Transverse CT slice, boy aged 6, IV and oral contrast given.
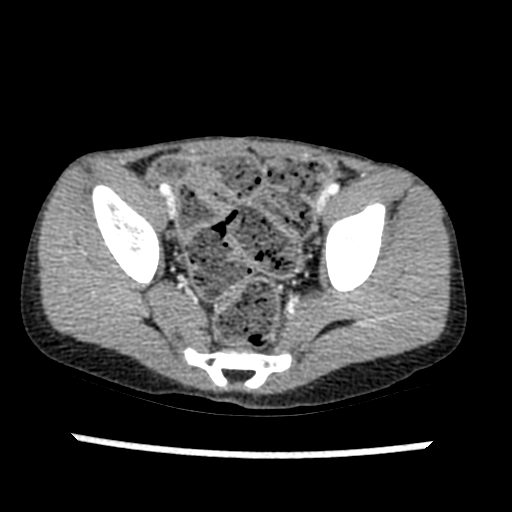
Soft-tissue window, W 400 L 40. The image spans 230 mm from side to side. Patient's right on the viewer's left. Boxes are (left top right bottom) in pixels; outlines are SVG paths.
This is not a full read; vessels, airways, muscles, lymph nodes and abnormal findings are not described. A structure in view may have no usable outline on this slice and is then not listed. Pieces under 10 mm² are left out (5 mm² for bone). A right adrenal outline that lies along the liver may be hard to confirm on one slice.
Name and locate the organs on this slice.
Small intestine at outline M230 151L250 152L258 158L262 174L257 185L221 215L195 225L178 240L173 230L177 209L174 193L164 182L148 184L145 179L148 167L159 155L169 152Z. Large intestine at outline M284 154L320 156L333 171L331 181L315 199L317 218L304 241L299 269L284 279L262 272L254 273L217 300L204 301L195 293L188 275L183 254L185 237L192 230L220 218L256 191L265 181L266 161Z. Rectum: outline M257 276L270 279L275 284L279 295V320L271 340L261 349L225 347L218 344L211 331L216 308L238 286Z. Bones: outline M99 185L106 186L114 192L151 226L156 235L159 248L158 263L154 274L146 283L129 276L105 244L95 217L92 198L94 189Z; outline M188 348H191L199 354H214L217 352H235L238 354L253 353L265 356L288 354L291 360L286 369L279 372H271L263 383L256 388L248 387L245 384L255 375L256 372L253 369L223 367L221 373L226 383L220 386L213 381L203 368L188 363L184 353Z; outline M375 203L384 207V222L374 266L367 278L359 285L351 290L339 291L333 286L327 270L325 250L328 233L337 221L355 215Z. Skin surface: outline M209 135L270 136L320 144L395 164L423 180L450 218L461 261L466 322L453 350L429 367L384 389L334 403L280 410L247 409L193 397L144 393L83 373L45 355L31 340L24 326L20 292L32 228L41 204L58 176L71 162L93 151Z.